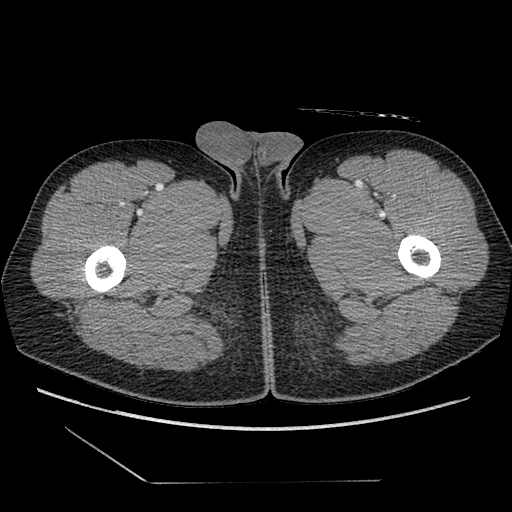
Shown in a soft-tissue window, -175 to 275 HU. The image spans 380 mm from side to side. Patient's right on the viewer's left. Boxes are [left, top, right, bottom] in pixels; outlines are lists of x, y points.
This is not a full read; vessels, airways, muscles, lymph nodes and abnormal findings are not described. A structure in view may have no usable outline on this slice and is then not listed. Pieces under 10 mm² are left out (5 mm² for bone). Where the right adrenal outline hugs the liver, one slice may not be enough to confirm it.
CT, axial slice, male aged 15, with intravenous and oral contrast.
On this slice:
- Gonad (testis): outline 213,121 224,121 247,132 290,133 297,136 302,143 294,154 285,159 263,164 252,153 241,167 234,169 217,161 198,146 196,134 199,128
- Skeleton: [83, 245, 126, 291]; [397, 235, 441, 278]
- Outer skin contour: outline 209,122 228,122 253,132 285,132 306,144 348,132 404,130 430,138 454,152 478,179 510,236 510,292 494,340 467,360 419,385 374,399 323,405 292,403 274,397 226,407 162,405 91,385 25,355 12,332 1,292 1,272 47,177 66,159 92,146 138,139 187,143